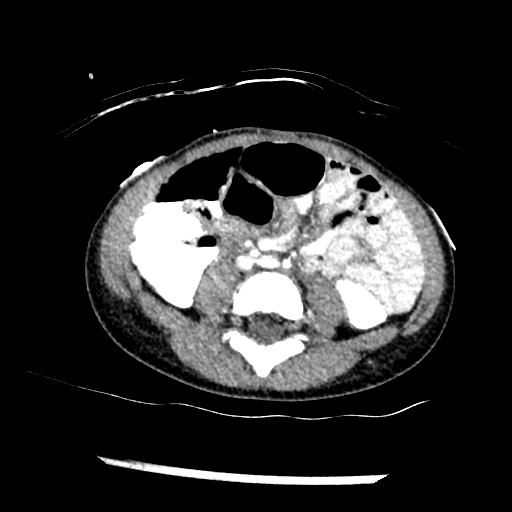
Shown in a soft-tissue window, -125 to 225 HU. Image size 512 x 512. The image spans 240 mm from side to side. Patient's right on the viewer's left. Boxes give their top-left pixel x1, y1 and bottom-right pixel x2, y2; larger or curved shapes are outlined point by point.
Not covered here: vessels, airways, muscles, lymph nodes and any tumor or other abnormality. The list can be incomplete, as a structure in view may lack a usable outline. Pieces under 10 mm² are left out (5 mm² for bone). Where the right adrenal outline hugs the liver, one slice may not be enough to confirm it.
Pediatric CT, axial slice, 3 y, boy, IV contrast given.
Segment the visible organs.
Large bowel at outline [258, 140, 295, 142, 320, 152, 327, 163, 321, 183, 304, 195, 278, 197, 275, 217, 265, 226, 252, 225, 223, 212, 215, 222, 221, 249, 201, 276, 192, 305, 182, 309, 168, 303, 150, 288, 134, 266, 129, 251, 134, 223, 157, 185, 172, 170, 201, 154]; outline [339, 279, 345, 279, 353, 282, 371, 294, 383, 306, 386, 313, 386, 319, 381, 323, 365, 330, 356, 330, 350, 327, 348, 324, 348, 310, 335, 284, 335, 282]. The small bowel is at outline [328, 156, 373, 174, 409, 216, 425, 259, 425, 276, 410, 311, 389, 315, 380, 300, 357, 282, 344, 277, 329, 279, 319, 272, 303, 272, 298, 265, 300, 252, 296, 249, 263, 252, 254, 239, 247, 237, 244, 239, 245, 249, 238, 255, 222, 255, 223, 241, 216, 223, 223, 215, 257, 228, 271, 225, 277, 216, 279, 199, 300, 198, 320, 187, 328, 169]. Bone: outline [229, 331, 236, 331, 258, 345, 264, 346, 292, 338, 299, 334, 303, 335, 306, 339, 300, 340, 303, 344, 303, 349, 300, 352, 291, 355, 276, 364, 267, 375, 263, 377, 259, 376, 245, 357, 230, 345, 228, 338, 223, 338, 224, 334]; outline [262, 272, 275, 272, 292, 282, 300, 297, 302, 317, 289, 319, 274, 311, 257, 310, 246, 315, 233, 311, 234, 294, 240, 290, 251, 276]. Body surface (skin) at outline [236, 128, 317, 134, 347, 143, 402, 179, 436, 213, 453, 248, 453, 300, 437, 341, 410, 369, 370, 389, 338, 397, 290, 402, 239, 399, 191, 387, 156, 371, 127, 353, 106, 332, 92, 307, 85, 279, 88, 241, 103, 209, 122, 182, 142, 164, 207, 134].